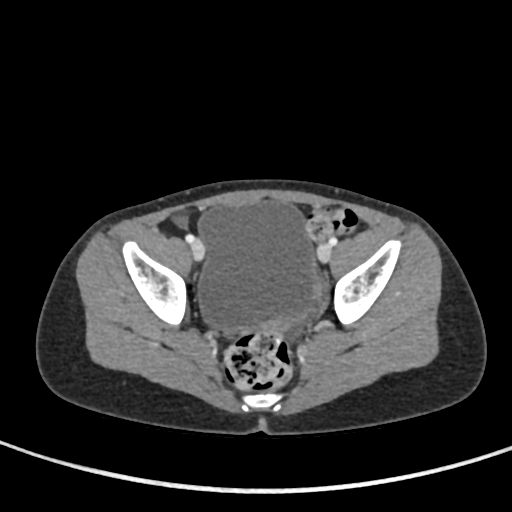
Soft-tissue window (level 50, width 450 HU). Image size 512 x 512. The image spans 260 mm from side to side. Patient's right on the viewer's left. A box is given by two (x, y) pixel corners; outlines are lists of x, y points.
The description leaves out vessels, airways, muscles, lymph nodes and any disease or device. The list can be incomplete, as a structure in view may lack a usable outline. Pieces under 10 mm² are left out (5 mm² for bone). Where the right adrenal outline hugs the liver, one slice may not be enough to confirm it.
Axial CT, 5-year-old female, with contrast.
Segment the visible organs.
Urinary bladder: outline (263, 200) (286, 202) (303, 218) (315, 266) (313, 304) (307, 313) (297, 318) (277, 318) (239, 329) (213, 327) (204, 320) (198, 302) (199, 278) (207, 258) (199, 234) (199, 220) (211, 208)
Rectum: outline (255, 330) (268, 330) (278, 334) (287, 344) (291, 359) (292, 371) (289, 379) (281, 385) (263, 391) (247, 391) (235, 387) (226, 378) (223, 368) (223, 355) (226, 349) (242, 335)
Uterus and cervix: (263, 319)-(295, 330)
Large intestine: (306, 206)-(359, 242)
Bones: outline (129, 241) (135, 242) (148, 257) (170, 269) (183, 280) (186, 301) (184, 314) (179, 323) (170, 324) (160, 318) (141, 296) (124, 259) (123, 247); (244, 394)-(280, 407); outline (390, 240) (398, 241) (400, 246) (396, 262) (386, 284) (361, 316) (348, 324) (343, 323) (334, 307) (336, 284) (342, 277) (368, 260)
Skin surface: outline (255, 178) (305, 180) (350, 190) (405, 208) (435, 230) (467, 279) (485, 332) (483, 374) (466, 398) (429, 417) (364, 431) (310, 437) (220, 437) (160, 430) (100, 417) (70, 405) (48, 387) (36, 360) (38, 320) (60, 263) (81, 235) (99, 219) (122, 208) (203, 184)